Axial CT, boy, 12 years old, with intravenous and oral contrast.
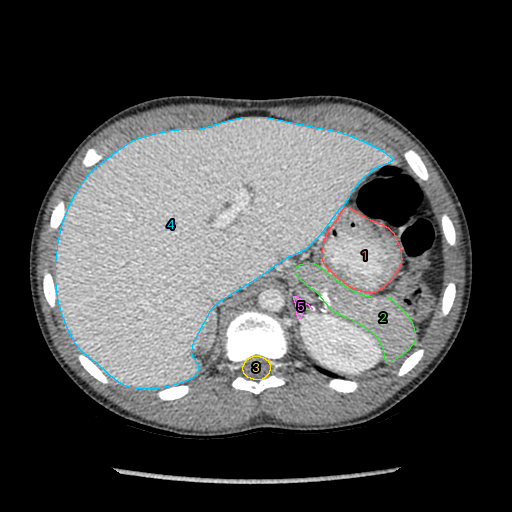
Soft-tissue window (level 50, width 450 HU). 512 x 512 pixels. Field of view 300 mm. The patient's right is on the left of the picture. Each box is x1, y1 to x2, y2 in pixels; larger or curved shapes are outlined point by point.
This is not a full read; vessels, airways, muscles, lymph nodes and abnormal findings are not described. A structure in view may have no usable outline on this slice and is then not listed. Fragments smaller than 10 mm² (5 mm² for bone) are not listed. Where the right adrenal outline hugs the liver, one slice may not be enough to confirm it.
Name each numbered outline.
1: stomach
2: pancreas
3: spinal canal
4: liver
5: left adrenal gland
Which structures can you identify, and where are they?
Liver at outline [241, 117, 267, 117, 341, 132, 382, 150, 393, 160, 375, 168, 358, 183, 307, 248, 282, 260, 211, 309, 192, 345, 191, 353, 198, 364, 195, 376, 158, 388, 123, 385, 77, 347, 60, 311, 55, 260, 67, 208, 86, 176, 132, 140, 169, 130, 204, 128]. Right adrenal gland at outline [212, 311, 216, 313, 216, 327, 213, 340, 208, 350, 199, 351, 196, 348, 196, 346, 207, 329]. Spinal canal at x1=242 y1=356 x2=270 y2=379. Left adrenal gland: x1=293 y1=296 x2=312 y2=319. Pancreas: outline [303, 263, 318, 265, 355, 292, 393, 300, 413, 324, 414, 343, 399, 357, 386, 361, 378, 339, 370, 331, 331, 310, 314, 290, 297, 277, 295, 268]. The left kidney is at outline [312, 311, 329, 314, 369, 333, 380, 347, 377, 362, 360, 371, 345, 372, 328, 367, 318, 361, 304, 347, 299, 330, 303, 316]. Stomach at outline [345, 207, 388, 227, 399, 244, 401, 264, 393, 277, 375, 292, 364, 292, 348, 286, 328, 270, 322, 261, 324, 238]. The large intestine is at outline [394, 164, 405, 168, 418, 182, 423, 192, 423, 202, 417, 215, 430, 218, 437, 231, 430, 254, 430, 268, 424, 277, 433, 298, 427, 315, 419, 321, 414, 320, 393, 296, 407, 265, 396, 230, 359, 211, 353, 200, 358, 187, 370, 175]. Skeleton at x1=44 y1=275 x2=55 y2=304; x1=50 y1=203 x2=64 y2=227; outline [82, 356, 90, 360, 101, 371, 106, 379, 104, 382, 100, 381, 87, 371, 80, 361, 80, 358]; x1=84 y1=150 x2=100 y2=165; x1=160 y1=386 x2=187 y2=399; x1=226 y1=312 x2=285 y2=361; outline [271, 376, 279, 378, 282, 381, 282, 383, 276, 387, 265, 388, 258, 393, 254, 393, 243, 389, 237, 389, 233, 385, 233, 382, 237, 378, 243, 378, 245, 380, 253, 382, 260, 382]; x1=330 y1=380 x2=355 y2=392; x1=400 y1=350 x2=422 y2=374; outline [409, 151, 414, 152, 423, 163, 427, 171, 426, 178, 424, 179, 420, 177, 410, 166, 405, 155]; x1=442 y1=216 x2=455 y2=243; x1=442 y1=284 x2=455 y2=313. The outer skin contour is at outline [314, 95, 353, 98, 384, 111, 425, 146, 453, 187, 469, 231, 471, 287, 465, 316, 452, 345, 434, 370, 396, 405, 369, 421, 346, 429, 308, 433, 269, 428, 228, 437, 195, 438, 147, 427, 112, 413, 86, 394, 55, 359, 34, 309, 30, 248, 38, 211, 53, 179, 92, 131, 120, 111, 141, 102, 169, 96, 269, 99].